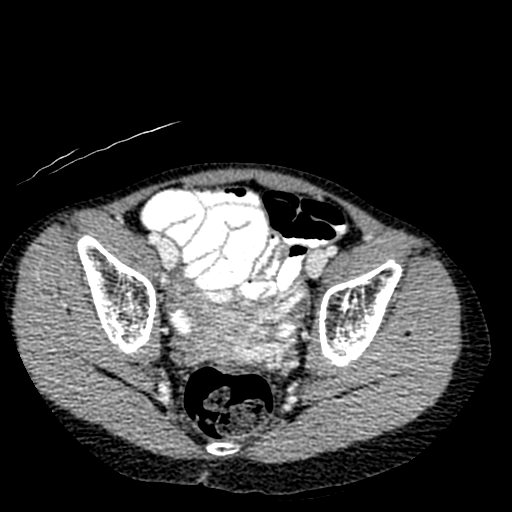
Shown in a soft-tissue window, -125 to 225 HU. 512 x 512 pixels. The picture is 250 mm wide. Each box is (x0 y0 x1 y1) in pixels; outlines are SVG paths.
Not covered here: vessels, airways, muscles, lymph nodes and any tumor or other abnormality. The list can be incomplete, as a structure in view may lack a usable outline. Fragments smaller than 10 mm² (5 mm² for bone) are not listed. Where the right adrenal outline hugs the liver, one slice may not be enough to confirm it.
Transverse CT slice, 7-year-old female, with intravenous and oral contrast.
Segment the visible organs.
Small intestine at outline M232 184H249L256 190L265 223L277 239L317 242L323 249L303 279L297 296L279 306L250 297L195 288L172 240L149 229L141 221L146 202L162 190Z. Urinary bladder at outline M195 299L245 302L269 311L275 323L276 338L257 358L244 363L190 359L183 347L178 314L182 306Z. Rectum at outline M205 366L251 370L270 383L276 395V408L271 421L258 436L246 441L220 440L209 436L192 422L184 406L185 389L192 374Z. Large intestine: outline M267 191L284 192L334 204L344 216L346 223L344 233L330 243L283 239L266 219L262 197Z. The bones are at outline M85 236L93 238L153 287L155 309L152 326L148 339L134 351L125 352L109 338L102 326L78 251V242Z; (207 442 236 454); outline M389 260L398 264L401 272L375 334L355 359L341 366L332 363L322 352L319 341V311L325 294L329 289L370 272Z. Skin surface at outline M216 161L279 164L334 182L423 231L449 255L470 282L488 329L487 362L470 394L447 425L401 465L347 485L289 495L231 493L147 482L122 473L92 452L64 425L40 393L20 355L1 300V254L33 223L63 206L117 190L171 168Z.